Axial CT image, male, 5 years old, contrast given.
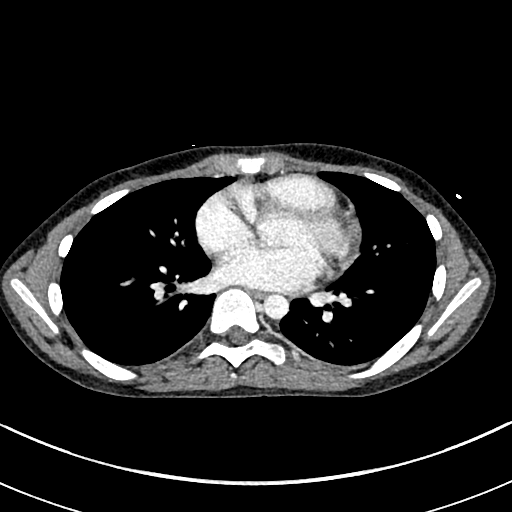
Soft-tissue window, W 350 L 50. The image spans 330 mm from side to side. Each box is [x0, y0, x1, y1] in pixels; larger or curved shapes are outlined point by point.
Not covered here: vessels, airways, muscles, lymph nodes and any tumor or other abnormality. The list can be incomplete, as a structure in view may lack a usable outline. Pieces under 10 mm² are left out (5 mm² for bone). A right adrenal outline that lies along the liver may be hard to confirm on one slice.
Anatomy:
| Structure | Location |
|---|---|
| Spinal canal | outline 236,325 244,328 247,334 243,342 236,344 231,342 228,338 229,329 |
| Right lung | outline 224,177 231,178 231,182 212,193 199,206 193,221 195,241 209,261 209,270 192,280 181,281 177,273 169,281 149,284 156,305 175,294 213,295 211,310 200,329 168,355 149,363 117,363 93,351 68,319 60,287 64,260 79,232 98,213 128,194 152,184 178,178 with a hole 175,231 179,235 175,239 177,244 173,246 169,239 with a hole 160,265 167,268 166,274 159,271 with a hole 182,298 188,303 180,311 177,304; [166, 284, 175, 292]; about 85.1 cm² on this slice |
| Left lung | outline 324,172 366,178 400,194 424,219 435,248 435,269 421,314 391,346 358,363 334,363 316,357 287,337 280,328 280,322 295,300 305,300 313,308 319,308 321,320 330,325 337,305 344,308 354,305 355,295 350,297 343,289 332,285 362,254 362,223 353,201 340,188 322,178 with a hole 374,243 380,253 377,256 371,249; about 62.6 cm² on this slice |
| Heart | outline 280,174 304,174 327,182 346,196 359,221 360,243 354,258 338,277 309,293 283,294 236,281 210,259 196,230 198,211 214,194 243,180; about 64.8 cm² on this slice |
| Esophagus | [253, 291, 266, 299] |
| Skeleton | outline 15,279 17,279 28,289 46,315 56,326 56,332 54,332 51,329 43,318 31,306 27,304 15,290 12,286 12,281; outline 52,283 56,284 59,287 61,293 62,304 57,314 54,313 50,307 48,299 48,288; [58, 235, 72, 256]; outline 84,350 87,350 108,362 129,371 134,376 123,380 108,377 95,368 84,357 82,353; outline 125,189 127,190 127,192 118,199 103,209 95,213 92,212 93,207 100,200 110,194; outline 255,339 268,344 276,349 278,347 282,348 284,360 278,364 272,359 254,353 245,358 236,367 222,355 213,353 205,357 199,356 208,346 214,342 229,348 235,348 244,346; outline 231,289 244,292 252,301 255,310 255,320 258,326 255,331 247,331 235,323 222,332 216,333 212,331 211,325 215,303 224,292; outline 254,158 263,159 263,162 259,166 259,169 255,172 245,172 242,170 242,167 238,164 238,160 240,159; outline 418,325 421,328 417,339 399,359 385,369 373,375 365,377 351,376 369,370 384,354 414,327; outline 366,173 376,174 390,179 399,186 399,189 395,190 378,183 367,177 365,175; outline 429,215 432,215 440,225 441,236 438,239 436,239 433,236 428,225 427,217; outline 474,279 478,279 479,284 447,316 436,330 431,335 429,335 428,332 430,329 441,317 448,305 459,291 468,282; outline 442,265 445,269 446,279 443,292 441,296 437,298 432,290 432,286 436,270 |
| Outer skin contour | outline 300,142 358,150 413,171 447,201 485,250 495,276 489,310 473,337 435,369 393,389 361,397 126,397 95,391 68,379 37,357 1,314 1,263 49,216 94,180 152,158 191,148 |